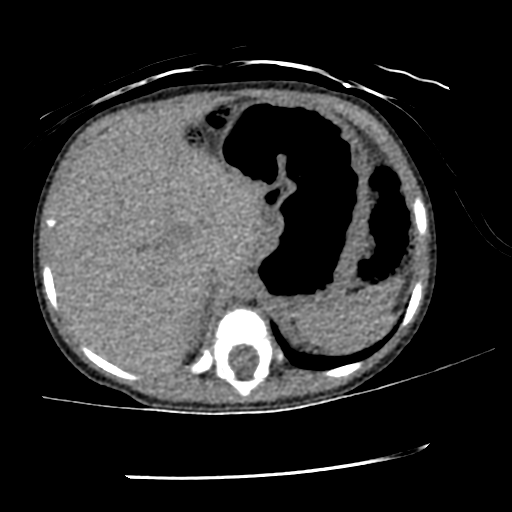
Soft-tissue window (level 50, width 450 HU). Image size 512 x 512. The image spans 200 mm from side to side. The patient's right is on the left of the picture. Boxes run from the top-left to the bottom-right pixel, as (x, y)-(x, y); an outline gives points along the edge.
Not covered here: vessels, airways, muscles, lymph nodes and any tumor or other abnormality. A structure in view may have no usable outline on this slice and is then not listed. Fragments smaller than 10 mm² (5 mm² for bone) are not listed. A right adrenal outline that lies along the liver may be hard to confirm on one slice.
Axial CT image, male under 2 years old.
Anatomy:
The spinal canal is at (228, 346)-(258, 376). The left lung is at outline (275, 329) (285, 341) (285, 343) (294, 352) (298, 354) (306, 354) (308, 356) (340, 358) (343, 356) (351, 356) (353, 354) (357, 354) (363, 350) (371, 348) (378, 343) (380, 343) (380, 345) (372, 353) (357, 361) (344, 363) (342, 365) (330, 367) (328, 369) (309, 369) (307, 367) (299, 367) (295, 365) (286, 356) (282, 346) (277, 339). The liver is at outline (204, 95) (221, 96) (223, 99) (184, 123) (179, 138) (188, 150) (233, 176) (254, 195) (261, 209) (259, 227) (236, 269) (217, 282) (192, 314) (178, 366) (161, 375) (139, 373) (112, 363) (90, 348) (76, 335) (62, 313) (51, 253) (60, 200) (74, 163) (99, 135) (147, 108). Spleen: outline (395, 277) (400, 278) (403, 284) (392, 302) (393, 325) (373, 342) (354, 351) (334, 353) (312, 345) (298, 330) (294, 318) (297, 308) (339, 296) (357, 294). Stomach at outline (259, 99) (306, 102) (333, 112) (358, 135) (365, 153) (361, 220) (344, 289) (325, 299) (277, 309) (260, 297) (252, 284) (251, 271) (274, 240) (277, 228) (275, 207) (290, 186) (280, 179) (267, 187) (251, 187) (228, 170) (220, 153) (220, 141) (231, 119) (246, 104). Pancreas at outline (264, 210) (271, 211) (275, 217) (274, 233) (269, 245) (255, 260) (251, 262) (248, 261) (246, 257) (258, 236). Small intestine at (256, 181)-(287, 208). Large intestine: outline (225, 101) (234, 102) (237, 106) (212, 144) (201, 152) (189, 148) (181, 137) (183, 127) (188, 122); outline (375, 159) (385, 160) (392, 165) (405, 184) (415, 219) (415, 242) (409, 259) (395, 275) (374, 285) (352, 289) (349, 282) (364, 215) (368, 171) (370, 163). Right kidney at (185, 318)-(204, 356). Skeleton: (43, 267)-(56, 306); outline (83, 348) (90, 350) (122, 371) (134, 376) (135, 378) (123, 378) (106, 371) (93, 362) (86, 355); outline (237, 309) (252, 311) (262, 320) (271, 347) (267, 374) (246, 395) (241, 394) (226, 379) (217, 374) (216, 360) (213, 357) (207, 369) (200, 372) (192, 370) (205, 350) (212, 357) (214, 355) (219, 323) (225, 315) with a hole (240, 343) (252, 345) (259, 355) (254, 379) (250, 381) (235, 380) (227, 362) (228, 352) (234, 345); (327, 363)-(359, 377); (404, 283)-(421, 324); (414, 199)-(426, 233). The outer skin contour is at outline (274, 78) (313, 82) (359, 96) (385, 117) (401, 139) (427, 193) (435, 230) (435, 277) (427, 308) (413, 334) (393, 358) (364, 383) (336, 399) (285, 411) (237, 415) (170, 413) (141, 405) (93, 381) (77, 369) (58, 347) (42, 314) (34, 283) (32, 238) (38, 202) (50, 169) (74, 129) (105, 106) (149, 90) (186, 82).